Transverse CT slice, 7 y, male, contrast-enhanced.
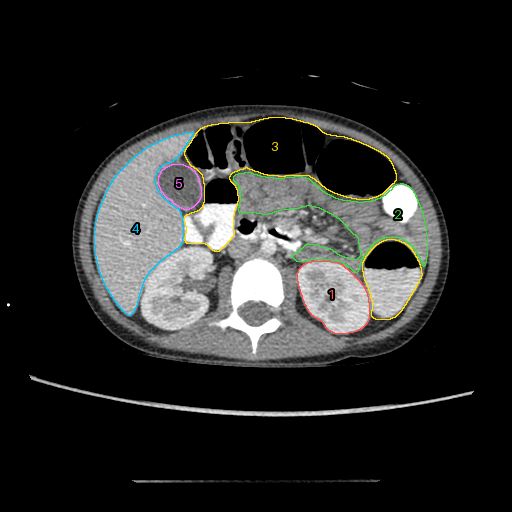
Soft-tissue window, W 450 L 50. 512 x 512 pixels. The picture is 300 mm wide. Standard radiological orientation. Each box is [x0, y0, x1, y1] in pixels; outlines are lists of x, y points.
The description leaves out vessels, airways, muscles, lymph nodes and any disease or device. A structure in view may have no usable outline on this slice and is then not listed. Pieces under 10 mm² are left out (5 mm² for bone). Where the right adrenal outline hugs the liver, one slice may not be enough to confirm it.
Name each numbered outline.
1: left kidney
2: small intestine
3: large intestine
4: liver
5: gallbladder
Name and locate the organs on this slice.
Liver at outline 186,132 193,134 180,154 164,164 155,176 161,195 181,212 182,242 149,272 137,305 128,315 109,293 98,269 94,246 98,209 113,178 135,155 164,138. The right kidney is at outline 189,246 200,246 213,256 202,280 186,275 181,281 185,291 195,291 206,296 208,309 198,320 185,327 173,330 157,327 146,321 141,313 144,286 161,263. The gallbladder is at [158, 164, 201, 209]. The large intestine is at outline 268,117 308,122 327,134 366,144 389,158 396,180 376,197 356,199 334,193 308,175 267,175 246,167 229,177 238,195 231,239 219,251 204,243 186,243 184,216 198,210 204,201 202,175 184,155 195,133 211,124 250,122; outline 386,239 395,239 407,244 419,261 422,275 406,304 395,317 375,319 371,316 372,301 364,280 362,262 376,244. The small intestine is at outline 244,172 274,178 302,176 336,198 358,202 379,198 396,184 408,185 415,193 425,221 425,265 413,247 398,237 376,241 362,258 357,272 336,260 296,261 291,254 307,243 356,259 360,255 358,238 338,218 310,205 268,214 239,212 240,191 233,176. Duodenum: outline 241,216 252,216 274,224 296,237 301,242 301,245 296,250 290,250 271,239 252,240 241,237 236,232 236,222. Spinal canal: [240, 301, 270, 325]. Left kidney at outline 311,261 340,263 361,282 369,302 369,319 362,328 348,333 334,333 311,315 304,304 297,281 298,269. Bones at outline 255,258 266,260 278,270 281,276 283,299 277,307 262,300 252,299 237,307 237,314 250,326 260,326 273,318 280,322 275,330 263,333 259,337 254,353 251,340 245,332 229,325 223,328 216,323 228,318 233,311 231,287 236,272 245,262. Skin surface: outline 242,104 311,108 358,122 399,149 427,180 447,229 447,274 432,313 401,347 374,357 348,359 317,367 243,367 177,361 148,355 122,342 91,308 76,273 72,231 78,202 95,170 117,147 156,124 199,110.